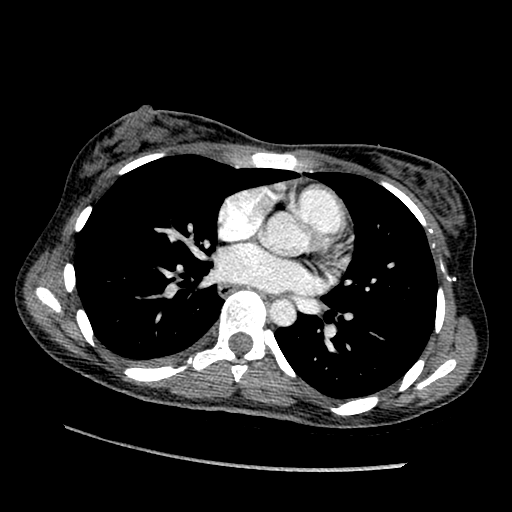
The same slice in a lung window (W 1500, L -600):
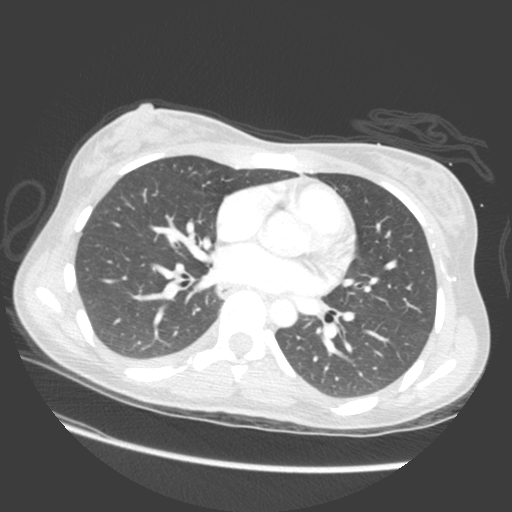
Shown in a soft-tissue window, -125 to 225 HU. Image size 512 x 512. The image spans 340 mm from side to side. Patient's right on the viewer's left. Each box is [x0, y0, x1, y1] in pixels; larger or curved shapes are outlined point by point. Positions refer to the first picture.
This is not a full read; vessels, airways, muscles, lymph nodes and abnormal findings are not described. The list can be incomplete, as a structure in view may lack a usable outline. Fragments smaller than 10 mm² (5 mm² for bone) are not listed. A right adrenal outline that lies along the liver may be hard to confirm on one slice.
CT, axial slice, female, 16 years old, contrast-enhanced.
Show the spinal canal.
Outline 237,332 245,333 252,338 252,346 245,353 235,353 228,346 229,338.
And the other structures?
Right breast: outline 143,105 149,105 155,111 169,110 206,117 244,133 247,138 242,142 204,138 149,147 115,161 83,185 71,183 68,174 82,148 104,128
Right lung: outline 184,154 209,158 236,169 271,168 288,170 296,176 228,195 217,213 216,242 210,253 195,243 190,226 187,236 172,229 166,230 171,240 181,241 195,257 211,264 197,287 214,286 222,304 216,320 187,347 147,359 125,357 110,350 97,338 84,309 74,269 77,240 96,203 121,176 154,160 with a hole 178,264 184,268 183,279 180,289 168,299 161,295 170,281 162,271 172,271
Heart: outline 301,177 311,178 333,191 349,214 353,247 338,281 327,291 316,295 277,295 236,282 219,281 214,272 213,256 218,240 218,213 223,201 243,190
Esophagus: [217, 284, 235, 297]
Left lung: outline 319,172 360,176 392,194 419,223 435,271 435,315 421,352 396,379 363,395 335,397 309,383 290,364 275,335 279,328 294,325 301,314 314,317 321,324 315,332 321,336 327,354 345,356 332,340 340,332 339,320 349,322 354,313 331,307 323,297 338,285 346,287 359,283 346,276 354,259 356,230 344,200 332,187 314,176 with a hole 393,259 396,266 387,270 385,265 with a hole 371,277 378,280 365,292 363,286 with a hole 367,329 388,340 383,342 371,336 with a hole 344,340 352,347 350,352 345,348
Left breast: outline 352,144 401,150 447,170 457,181 471,206 475,226 471,248 462,254 452,252 438,221 420,197 401,181 351,161 346,152
Bones: outline 38,288 45,288 49,291 57,301 60,307 59,311 56,311 40,299 36,293; outline 67,264 70,264 72,266 75,279 73,287 70,291 66,289 63,275 64,268; [75, 207, 91, 230]; outline 79,310 83,311 87,317 92,331 91,337 93,344 91,344 84,337 78,325 76,316; outline 152,154 162,155 123,173 119,172 123,167 130,162; outline 167,366 174,369 184,366 184,368 173,375 152,381 136,380 129,377 125,373 126,370 129,368 158,368; outline 240,291 252,291 259,296 264,305 265,319 261,328 264,331 269,330 273,334 281,353 294,373 293,376 288,375 279,366 272,350 265,343 262,357 246,359 244,356 252,348 253,340 244,331 237,331 228,338 228,347 234,354 232,359 216,360 199,370 188,362 190,358 193,361 199,352 211,350 216,345 224,304 231,295; [231, 365, 247, 381]; outline 257,153 288,154 293,156 295,159 295,165 291,169 256,166 253,162 252,156; outline 367,397 375,397 377,401 375,405 363,412 342,415 332,410 332,408 338,408 348,402; outline 383,183 389,184 405,194 421,212 425,220 425,224 421,223 411,210 396,195 385,187; outline 419,360 423,361 422,370 419,375 405,389 401,390 400,387 404,376; outline 451,359 455,361 455,365 449,372 435,379 420,389 417,387 418,384 427,379 442,364; outline 440,289 443,293 445,309 442,325 439,331 436,331 435,324 437,297 438,291
Skin surface: outline 143,103 150,103 152,108 210,118 266,142 385,146 422,156 446,169 462,187 473,211 473,275 487,319 487,355 471,386 449,403 404,423 370,429 322,429 241,413 198,411 147,403 98,385 51,357 35,341 18,314 14,296 16,278 52,216 70,167 80,150 106,126